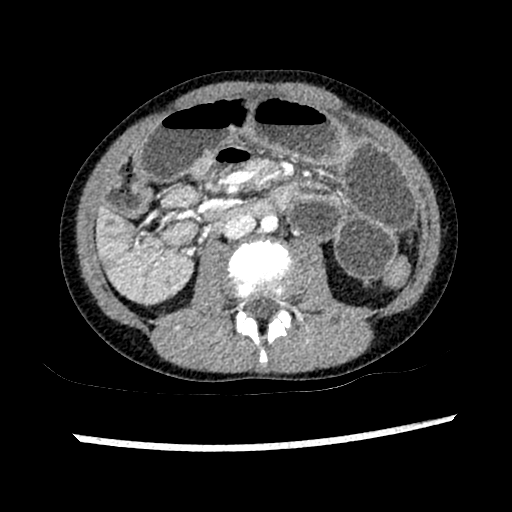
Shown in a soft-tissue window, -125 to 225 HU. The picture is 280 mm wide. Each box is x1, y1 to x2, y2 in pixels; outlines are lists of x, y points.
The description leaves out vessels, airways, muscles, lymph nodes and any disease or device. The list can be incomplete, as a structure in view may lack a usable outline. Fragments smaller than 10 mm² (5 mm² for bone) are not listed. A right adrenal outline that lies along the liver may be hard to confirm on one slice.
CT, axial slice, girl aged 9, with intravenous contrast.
Anatomy:
| Label | Position |
|---|---|
| Small intestine | outline [99, 206, 134, 224, 137, 229, 134, 242, 182, 220, 194, 222, 198, 229, 196, 234, 191, 241, 178, 248, 195, 263, 185, 285, 171, 297, 153, 304, 141, 304, 122, 295, 109, 280, 99, 258, 95, 237, 95, 216]; outline [244, 95, 280, 96, 327, 110, 343, 121, 350, 139, 371, 137, 386, 146, 403, 164, 415, 189, 418, 214, 414, 224, 396, 237, 397, 254, 378, 276, 362, 279, 352, 275, 336, 259, 333, 239, 310, 239, 274, 214, 262, 217, 235, 215, 223, 224, 218, 237, 208, 237, 211, 224, 203, 214, 213, 208, 237, 207, 244, 202, 241, 196, 213, 194, 186, 209, 162, 207, 161, 197, 180, 182, 155, 183, 144, 177, 139, 148, 148, 133, 165, 115, 178, 108] |
| Large intestine | outline [133, 149, 137, 151, 139, 171, 144, 180, 152, 188, 153, 195, 150, 203, 141, 214, 134, 218, 127, 218, 107, 207, 102, 202, 102, 198, 120, 162, 125, 155]; x1=381 y1=254 x2=411 y2=289 |
| Bones | x1=228 y1=240 x2=290 y2=296; outline [240, 311, 243, 312, 247, 317, 250, 317, 255, 321, 259, 338, 259, 342, 257, 344, 248, 335, 243, 334, 237, 330, 237, 315]; x1=259 y1=350 x2=267 y2=362; x1=267 y1=310 x2=290 y2=342 |
| Skin surface | outline [266, 69, 303, 70, 352, 86, 382, 105, 423, 145, 441, 170, 455, 207, 457, 248, 449, 280, 434, 309, 407, 340, 377, 361, 347, 375, 315, 381, 246, 379, 203, 383, 159, 373, 111, 347, 88, 324, 74, 303, 60, 259, 60, 222, 66, 196, 91, 152, 122, 120, 148, 100, 205, 74] |